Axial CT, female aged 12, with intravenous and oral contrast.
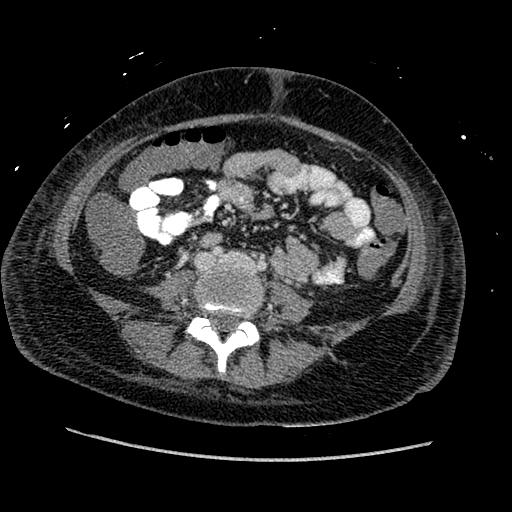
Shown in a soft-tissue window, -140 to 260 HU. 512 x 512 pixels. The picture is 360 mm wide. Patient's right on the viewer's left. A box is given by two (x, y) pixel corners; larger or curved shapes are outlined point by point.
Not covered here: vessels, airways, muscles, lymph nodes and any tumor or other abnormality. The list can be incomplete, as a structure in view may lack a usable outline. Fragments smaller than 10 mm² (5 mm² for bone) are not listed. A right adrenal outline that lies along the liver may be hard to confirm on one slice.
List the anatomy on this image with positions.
| Organ or tissue | Where |
|---|---|
| Large bowel | outline (99, 191) (107, 191) (118, 197) (135, 213) (137, 218) (142, 248) (138, 269) (131, 277) (117, 277) (104, 271) (94, 256) (85, 209) (89, 199); outline (208, 125) (217, 125) (228, 130) (246, 128) (249, 134) (244, 141) (234, 144) (227, 151) (217, 167) (211, 169) (188, 167) (158, 174) (130, 191) (120, 187) (119, 175) (122, 169) (150, 142) (175, 130); outline (377, 184) (385, 184) (398, 196) (404, 209) (406, 225) (401, 242) (393, 256) (374, 275) (365, 277) (359, 270) (358, 251) (371, 244) (377, 237) (372, 207) (372, 191) |
| Small bowel | outline (274, 148) (289, 151) (302, 162) (333, 173) (370, 207) (369, 225) (375, 229) (376, 235) (363, 246) (353, 249) (338, 283) (307, 286) (292, 281) (274, 268) (271, 255) (290, 236) (295, 236) (326, 260) (337, 254) (342, 242) (319, 226) (325, 215) (309, 202) (297, 196) (276, 195) (266, 185) (257, 190) (255, 205) (269, 202) (275, 212) (269, 218) (253, 220) (241, 209) (225, 203) (215, 209) (212, 221) (188, 229) (170, 244) (152, 239) (143, 232) (137, 212) (130, 203) (130, 195) (134, 191) (151, 181) (177, 177) (183, 182) (182, 190) (175, 196) (163, 195) (159, 211) (170, 213) (180, 209) (189, 212) (198, 208) (209, 195) (204, 179) (217, 178) (229, 156) (239, 151); (199, 231)-(221, 249) |
| Bone | outline (196, 317) (207, 319) (210, 323) (210, 327) (216, 333) (219, 341) (223, 344) (236, 331) (238, 326) (242, 322) (246, 321) (254, 325) (258, 333) (258, 339) (251, 345) (240, 346) (231, 351) (226, 357) (224, 371) (222, 372) (218, 369) (218, 355) (215, 350) (208, 343) (194, 337) (187, 330) (193, 319); (204, 303)-(240, 311) |
| Body surface (skin) | outline (230, 66) (263, 66) (302, 72) (353, 90) (399, 129) (443, 190) (463, 245) (463, 308) (453, 358) (447, 371) (435, 386) (406, 404) (360, 421) (325, 427) (223, 427) (193, 423) (115, 401) (56, 377) (31, 363) (18, 348) (1, 296) (1, 254) (48, 174) (75, 144) (133, 100) (177, 78) |